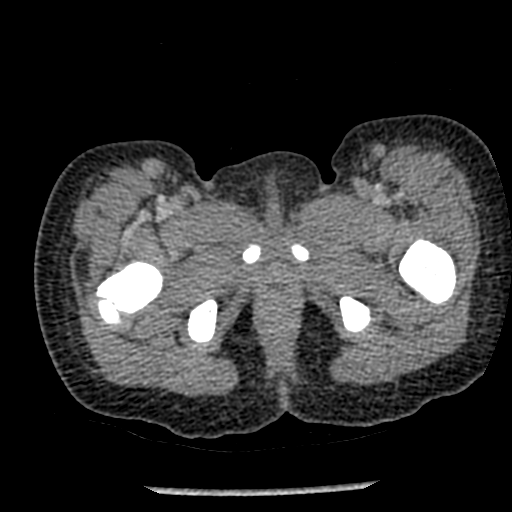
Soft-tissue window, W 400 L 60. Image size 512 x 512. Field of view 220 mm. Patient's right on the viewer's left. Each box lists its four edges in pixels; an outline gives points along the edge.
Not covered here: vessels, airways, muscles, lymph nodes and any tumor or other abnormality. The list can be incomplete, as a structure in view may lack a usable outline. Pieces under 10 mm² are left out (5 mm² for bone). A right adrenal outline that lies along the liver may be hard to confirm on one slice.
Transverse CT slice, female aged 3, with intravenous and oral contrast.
Anatomy:
[{"structure": "right proximal femur", "location": ["outline (134, 261) (150, 264) (159, 271) (162, 277) (161, 289) (139, 310) (133, 313) (120, 312) (116, 322) (108, 322) (100, 315) (97, 306) (100, 297) (96, 290) (105, 280)"]},
{"structure": "rectum", "location": ["outline (269, 292) (291, 293) (299, 296) (302, 300) (302, 313) (295, 349) (289, 363) (286, 364) (273, 363) (267, 358) (254, 324) (254, 302) (261, 294)"]},
{"structure": "left proximal femur", "location": ["outline (416, 241) (425, 241) (443, 249) (453, 262) (455, 284) (448, 298) (441, 303) (432, 302) (413, 288) (398, 270) (398, 264) (402, 256) (409, 246)"]},
{"structure": "other bones", "location": ["outline (209, 299) (212, 299) (217, 306) (214, 332) (211, 338) (206, 342) (197, 342) (192, 339) (189, 335) (188, 321) (191, 312) (200, 304)", "left=243, top=245, right=260, bottom=263", "left=292, top=244, right=308, bottom=260", "outline (344, 296) (348, 296) (363, 304) (369, 310) (370, 319) (367, 325) (359, 331) (351, 331) (347, 329) (344, 325) (340, 308) (340, 300)"]},
{"structure": "skin surface", "location": ["outline (410, 114) (439, 115) (470, 129) (487, 149) (510, 208) (507, 212) (511, 240) (510, 303) (491, 354) (471, 384) (406, 417) (380, 425) (345, 428) (282, 419) (245, 435) (210, 440) (182, 437) (147, 423) (107, 417) (86, 408) (74, 398) (47, 351) (38, 321) (33, 281) (34, 253) (42, 214) (55, 182) (73, 159) (101, 144) (147, 139) (178, 146) (205, 170) (215, 170) (268, 152) (292, 152) (323, 163) (356, 126) (370, 120)"]}]